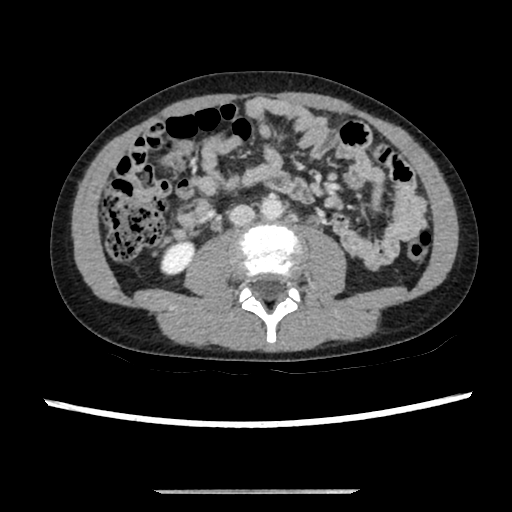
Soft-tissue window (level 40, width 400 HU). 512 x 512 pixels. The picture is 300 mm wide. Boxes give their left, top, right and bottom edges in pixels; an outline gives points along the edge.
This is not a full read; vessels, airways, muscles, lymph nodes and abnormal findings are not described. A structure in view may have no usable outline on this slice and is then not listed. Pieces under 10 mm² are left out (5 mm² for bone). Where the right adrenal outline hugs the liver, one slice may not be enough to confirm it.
Axial CT image, male, 9 years old, contrast-enhanced.
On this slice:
The large intestine is at outline (113, 176) (130, 180) (135, 186) (134, 196) (138, 201) (146, 202) (156, 196) (165, 198) (169, 205) (165, 217) (167, 230) (163, 238) (154, 247) (143, 247) (133, 259) (123, 262) (113, 260) (106, 252) (104, 238) (107, 227) (98, 214) (102, 190); left=406, top=230, right=432, bottom=263; 16.4 cm². Small intestine at outline (252, 97) (274, 98) (303, 106) (315, 115) (327, 118) (330, 128) (336, 128) (348, 119) (366, 122) (373, 135) (366, 153) (371, 156) (379, 143) (388, 144) (415, 171) (418, 181) (416, 193) (428, 201) (424, 217) (429, 228) (423, 228) (408, 241) (400, 240) (399, 256) (392, 263) (375, 271) (361, 264) (344, 249) (338, 235) (332, 231) (331, 215) (334, 211) (343, 213) (358, 234) (370, 240) (380, 240) (393, 206) (392, 180) (386, 178) (384, 181) (382, 204) (376, 215) (368, 206) (372, 182) (367, 181) (360, 189) (352, 189) (342, 176) (352, 161) (350, 158) (336, 158) (333, 149) (319, 159) (312, 158) (297, 145) (296, 132) (290, 123) (265, 110) (269, 136) (264, 138) (254, 133) (247, 142) (220, 156) (217, 164) (221, 172) (229, 177) (260, 164) (265, 159) (261, 153) (262, 145) (269, 142) (283, 159) (280, 169) (305, 179) (315, 198) (313, 201) (296, 201) (264, 184) (209, 196) (194, 193) (188, 199) (179, 198) (173, 189) (165, 197) (154, 194) (149, 199) (140, 200) (136, 197) (134, 181) (114, 173) (125, 148) (152, 122) (224, 102) (235, 103) (237, 111) (244, 115) (244, 103) with a hole (168, 141) (170, 150) (159, 159) (162, 166) (182, 171) (186, 159) (198, 148) (201, 151) (200, 168) (204, 173) (183, 176) (173, 185) (167, 178) (156, 180) (155, 166) (148, 161) (148, 152) (160, 149); 71.5 cm². The right kidney is at left=160, top=242, right=194, bottom=275; 2.9 cm². Bones: outline (293, 288) (297, 291) (299, 297) (296, 303) (297, 306) (294, 310) (287, 313) (277, 322) (275, 326) (275, 339) (273, 341) (269, 341) (266, 323) (258, 315) (252, 311) (245, 309) (242, 306) (240, 295) (244, 289) (247, 289) (252, 296) (260, 303) (263, 309) (268, 314) (271, 314) (276, 307) (288, 297) (289, 291); left=241, top=225, right=296, bottom=274. Skin surface at outline (247, 70) (312, 74) (353, 88) (403, 116) (445, 155) (457, 172) (473, 209) (478, 256) (467, 293) (443, 321) (402, 343) (342, 357) (297, 362) (211, 361) (154, 355) (118, 347) (93, 333) (70, 311) (54, 279) (50, 234) (58, 196) (78, 158) (115, 119) (149, 96) (191, 78).